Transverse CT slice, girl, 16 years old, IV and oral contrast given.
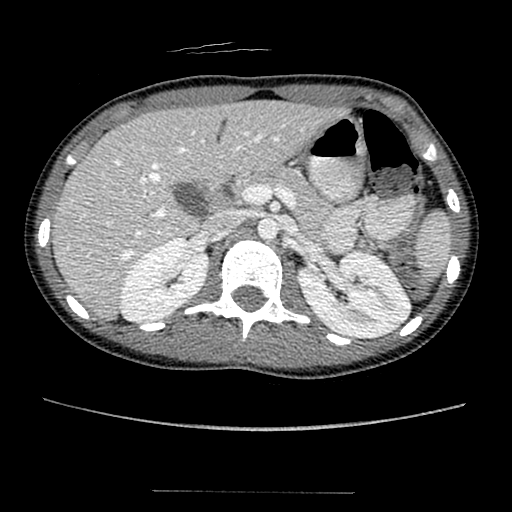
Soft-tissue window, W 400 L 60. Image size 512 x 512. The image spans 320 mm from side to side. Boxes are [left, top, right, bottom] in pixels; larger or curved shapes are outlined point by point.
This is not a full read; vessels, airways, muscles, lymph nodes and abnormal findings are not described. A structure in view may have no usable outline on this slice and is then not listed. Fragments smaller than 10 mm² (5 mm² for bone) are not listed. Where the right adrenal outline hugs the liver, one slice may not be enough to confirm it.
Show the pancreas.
Outline 279,167 297,170 319,196 332,205 333,207 321,226 318,235 309,236 296,221 294,212 297,200 292,191 281,183 274,185 251,184 240,192 240,198 234,204 225,205 221,201 220,192 231,181.
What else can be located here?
- Spinal canal: [234, 285, 265, 310]
- Liver: outline 245,100 276,100 347,110 320,129 295,154 276,165 173,181 169,187 169,201 175,210 197,224 196,230 168,238 139,256 121,282 117,316 104,319 95,314 62,276 51,244 56,207 76,167 100,137 142,114
- Gallbladder: [171, 180, 208, 219]
- Spleen: [414, 209, 450, 282]
- Stomach: outline 345,115 352,116 361,131 365,172 361,189 356,197 346,203 334,203 314,188 301,165 301,155 315,136
- Duodenum: [208, 178, 224, 197]
- Small intestine: outline 406,193 411,194 413,199 411,217 405,227 392,239 387,249 380,249 362,229 358,233 355,246 346,254 334,255 321,246 319,236 336,207 366,196 390,200
- Large intestine: outline 364,108 377,110 393,120 405,133 422,165 425,203 413,241 412,258 416,275 428,285 429,290 418,302 412,300 389,262 390,248 410,223 416,201 410,191 382,197 373,189 360,118 360,111
- Right kidney: outline 178,237 186,239 192,251 207,253 209,266 203,285 175,310 160,319 143,323 128,321 121,315 119,306 122,288 131,268 154,248
- Left kidney: outline 353,253 369,253 381,259 409,300 407,317 389,333 371,338 337,333 320,320 302,294 298,279 300,269 312,270 334,289 344,282 339,268 341,259
- Bones: [38, 219, 50, 246]; [66, 295, 88, 318]; [67, 156, 75, 164]; [140, 321, 164, 331]; outline 244,240 253,240 266,245 278,257 282,269 279,294 281,304 292,313 306,316 309,319 307,323 294,319 284,319 278,323 257,320 244,337 242,320 238,316 225,317 212,311 184,312 188,308 219,300 222,294 221,272 224,258 230,248 with a hole 243,284 259,286 269,299 254,312 244,311 230,295 234,289; [326, 333, 350, 345]; [400, 316, 421, 335]; [423, 144, 435, 159]; [446, 256, 459, 283]; [447, 189, 459, 211]
- Skin surface: outline 201,74 362,76 395,86 418,104 453,153 467,179 479,227 477,255 469,286 451,317 424,345 393,363 327,379 283,379 244,369 177,371 149,367 106,353 81,338 54,312 32,277 24,249 28,204 46,162 67,134 106,102 153,83